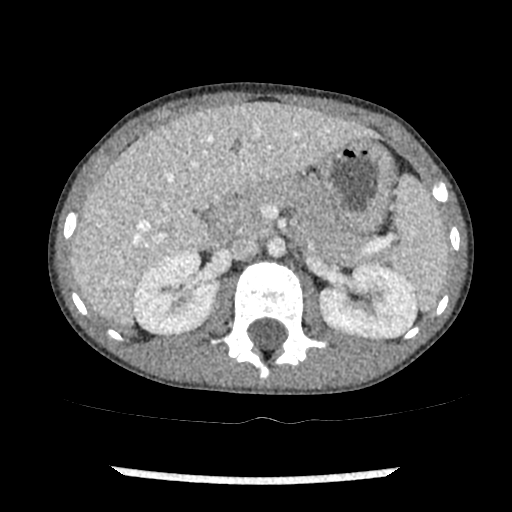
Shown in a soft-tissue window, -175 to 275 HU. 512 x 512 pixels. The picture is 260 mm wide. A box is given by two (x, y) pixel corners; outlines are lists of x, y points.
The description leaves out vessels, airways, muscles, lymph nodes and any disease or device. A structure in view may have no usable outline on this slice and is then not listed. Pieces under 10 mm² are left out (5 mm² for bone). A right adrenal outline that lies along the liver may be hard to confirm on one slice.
Pediatric CT, axial slice, 9 y, boy, with intravenous contrast.
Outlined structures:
Liver at outline (252, 102) (282, 103) (313, 110) (362, 125) (382, 137) (344, 141) (328, 148) (299, 171) (265, 179) (212, 205) (194, 209) (194, 214) (205, 225) (206, 246) (169, 252) (140, 274) (131, 295) (132, 321) (129, 325) (120, 326) (100, 316) (84, 297) (72, 267) (78, 222) (98, 179) (130, 145) (168, 122) (208, 108). Right kidney: outline (181, 250) (192, 250) (200, 257) (194, 281) (196, 285) (212, 281) (219, 283) (215, 299) (205, 320) (193, 329) (172, 335) (149, 332) (138, 324) (134, 315) (133, 294) (136, 284) (149, 267) (165, 256). The duodenum is at outline (212, 217) (217, 219) (225, 226) (229, 235) (225, 245) (216, 250) (211, 250) (208, 245) (209, 221). Pancreas: outline (283, 178) (291, 179) (297, 184) (301, 212) (310, 225) (323, 230) (343, 229) (364, 238) (365, 241) (360, 246) (362, 254) (372, 254) (391, 246) (391, 259) (385, 263) (365, 262) (349, 266) (328, 261) (317, 251) (313, 238) (301, 230) (298, 213) (274, 203) (267, 203) (261, 208) (262, 216) (273, 225) (269, 234) (260, 238) (233, 236) (215, 212) (216, 208) (263, 182). The vertebral canal is at outline (262, 317) (273, 318) (282, 323) (286, 328) (286, 335) (284, 339) (274, 347) (260, 347) (253, 343) (248, 337) (248, 325) (253, 320). Small bowel at outline (304, 176) (317, 176) (321, 180) (343, 223) (342, 227) (322, 228) (308, 221) (304, 214) (299, 185) (299, 179). Stomach: outline (356, 140) (372, 140) (381, 144) (395, 163) (395, 176) (385, 217) (379, 228) (367, 233) (356, 231) (346, 224) (319, 169) (319, 161) (327, 151). The left kidney is at outline (365, 264) (392, 268) (408, 278) (415, 289) (417, 314) (411, 326) (397, 337) (384, 339) (350, 335) (330, 327) (322, 318) (319, 300) (321, 291) (326, 287) (340, 288) (356, 302) (364, 299) (354, 283) (352, 271). Spleen at outline (405, 173) (411, 174) (429, 194) (439, 213) (446, 237) (447, 261) (441, 290) (433, 306) (424, 312) (420, 309) (416, 286) (394, 265) (392, 259) (399, 239) (394, 221) (395, 198) (398, 184). The bone is at (63, 212)-(76, 238); (72, 293)-(87, 314); (108, 330)-(121, 339); outline (260, 262) (284, 266) (296, 276) (302, 294) (300, 323) (303, 334) (311, 340) (325, 343) (323, 347) (307, 348) (305, 358) (295, 365) (279, 364) (276, 361) (284, 351) (287, 328) (276, 318) (256, 318) (248, 325) (246, 332) (253, 344) (251, 351) (268, 370) (265, 377) (261, 377) (260, 368) (249, 361) (239, 362) (231, 357) (228, 354) (229, 346) (224, 341) (233, 328) (238, 280) (248, 266); (405, 327)-(418, 338); (432, 182)-(447, 201); (436, 295)-(448, 314); (449, 227)-(460, 250). Body surface (skin) at outline (229, 82) (303, 86) (377, 104) (407, 122) (455, 180) (467, 207) (473, 237) (473, 264) (467, 294) (444, 333) (393, 375) (360, 389) (306, 395) (249, 394) (176, 387) (138, 375) (108, 359) (88, 344) (64, 315) (50, 281) (48, 242) (58, 200) (75, 167) (120, 119) (143, 104) (179, 90).